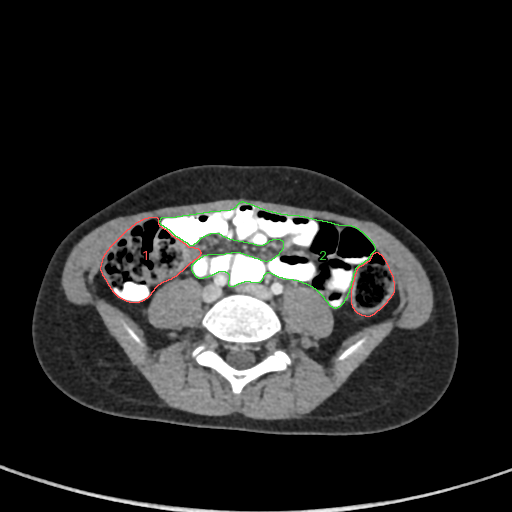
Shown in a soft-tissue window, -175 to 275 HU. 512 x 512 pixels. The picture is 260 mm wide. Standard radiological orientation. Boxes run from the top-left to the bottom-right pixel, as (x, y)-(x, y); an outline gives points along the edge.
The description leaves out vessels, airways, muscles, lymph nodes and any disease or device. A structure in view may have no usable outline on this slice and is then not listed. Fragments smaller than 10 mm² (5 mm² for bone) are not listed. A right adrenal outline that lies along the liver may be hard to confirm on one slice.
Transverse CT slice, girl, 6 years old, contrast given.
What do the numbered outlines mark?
1: large intestine
2: small intestine
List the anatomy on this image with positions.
[{"structure": "large intestine", "location": ["outline (148, 217) (157, 217) (160, 226) (189, 247) (198, 248) (201, 253) (176, 276) (159, 284) (147, 298) (139, 302) (129, 302) (112, 291) (100, 266) (109, 247) (132, 225)", "(351, 252)-(394, 316)"]},
{"structure": "small intestine", "location": ["outline (241, 201) (281, 214) (351, 225) (372, 241) (375, 250) (355, 269) (347, 297) (340, 306) (330, 306) (305, 283) (269, 272) (260, 282) (245, 281) (234, 286) (228, 285) (229, 275) (224, 271) (203, 278) (194, 275) (191, 265) (203, 255) (240, 252) (267, 261) (282, 249) (283, 242) (279, 239) (256, 245) (218, 233) (206, 235) (189, 245) (159, 222) (161, 217) (229, 210)"]},
{"structure": "skeleton", "location": ["outline (200, 346) (203, 347) (199, 352) (200, 353) (204, 351) (212, 351) (226, 364) (236, 370) (246, 370) (252, 368) (277, 351) (282, 351) (289, 358) (290, 362) (284, 369) (262, 373) (246, 383) (239, 393) (235, 393) (231, 383) (223, 375) (214, 368) (202, 365) (196, 360) (193, 352)", "outline (235, 295) (250, 296) (266, 304) (276, 316) (279, 322) (279, 329) (265, 339) (245, 342) (229, 341) (212, 333) (203, 324) (206, 314) (224, 298)", "outline (361, 340) (363, 341) (354, 351) (344, 358) (340, 359) (340, 356) (346, 350)"]},
{"structure": "outer skin contour", "location": ["outline (202, 165) (279, 165) (319, 172) (372, 201) (422, 241) (445, 274) (457, 321) (457, 357) (453, 374) (445, 391) (431, 408) (408, 423) (374, 433) (260, 433) (111, 415) (75, 401) (49, 379) (36, 355) (32, 321) (44, 274) (58, 246) (86, 219) (136, 188) (169, 172)"]}]